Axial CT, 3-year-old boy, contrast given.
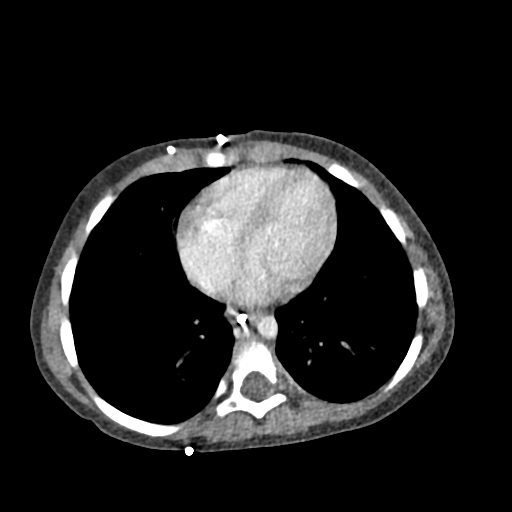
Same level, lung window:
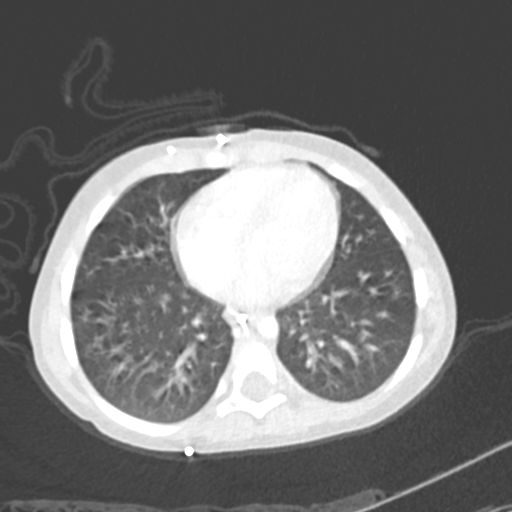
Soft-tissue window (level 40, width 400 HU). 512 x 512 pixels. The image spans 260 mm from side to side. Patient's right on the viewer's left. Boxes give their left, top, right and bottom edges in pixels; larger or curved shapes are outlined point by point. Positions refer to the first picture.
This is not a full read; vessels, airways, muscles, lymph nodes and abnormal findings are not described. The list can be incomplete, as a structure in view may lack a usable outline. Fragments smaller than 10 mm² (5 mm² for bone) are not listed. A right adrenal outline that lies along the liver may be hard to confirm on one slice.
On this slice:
- Right lung: outline (222, 167) (228, 171) (203, 187) (180, 212) (173, 242) (188, 282) (225, 307) (223, 314) (234, 339) (229, 363) (209, 401) (187, 419) (176, 423) (156, 423) (134, 417) (100, 396) (80, 367) (69, 311) (80, 255) (94, 227) (119, 195) (137, 180) (166, 172)
- Heart: outline (256, 164) (304, 165) (317, 174) (333, 195) (336, 234) (328, 256) (301, 292) (279, 305) (247, 308) (220, 302) (190, 283) (177, 249) (176, 235) (182, 210) (201, 190) (235, 169)
- Esophagus: left=231, top=308, right=258, bottom=337
- Vertebral canal: left=241, top=371, right=272, bottom=402
- Left lung: outline (316, 168) (354, 188) (376, 209) (401, 246) (413, 278) (417, 310) (407, 350) (384, 382) (352, 401) (330, 401) (311, 393) (292, 376) (276, 353) (279, 331) (276, 311) (316, 283) (334, 250) (338, 235) (337, 193)
- Bone: left=60, top=320, right=76, bottom=365; outline (73, 257) (76, 259) (73, 278) (67, 300) (64, 303) (62, 300) (61, 293) (61, 278) (66, 265); left=86, top=196, right=111, bottom=231; outline (96, 397) (122, 413) (138, 420) (160, 426) (174, 427) (177, 429) (165, 435) (150, 435) (147, 433) (131, 429) (115, 421) (104, 413) (96, 403); left=207, top=153, right=224, bottom=165; outline (253, 342) (257, 345) (263, 345) (269, 352) (275, 368) (276, 380) (273, 383) (260, 371) (252, 370) (243, 378) (239, 388) (240, 394) (244, 398) (257, 403) (276, 394) (283, 395) (285, 399) (269, 409) (261, 417) (257, 417) (249, 411) (242, 409) (235, 409) (223, 415) (219, 415) (217, 410) (218, 406) (227, 400) (233, 392) (234, 380) (232, 376) (238, 367) (236, 361) (244, 350) (249, 348); left=217, top=381, right=225, bottom=395; left=329, top=164, right=358, bottom=186; left=381, top=209, right=405, bottom=241; outline (417, 336) (421, 337) (421, 344) (413, 364) (397, 382) (391, 387) (389, 387) (408, 353) (413, 340); left=414, top=269, right=428, bottom=306
- Body surface (skin): outline (257, 130) (307, 133) (337, 142) (368, 160) (402, 194) (431, 236) (449, 277) (454, 323) (445, 358) (426, 385) (389, 415) (364, 427) (317, 439) (259, 448) (184, 452) (143, 447) (112, 437) (64, 403) (49, 386) (36, 361) (30, 331) (32, 302) (56, 232) (88, 181) (125, 154) (170, 140)